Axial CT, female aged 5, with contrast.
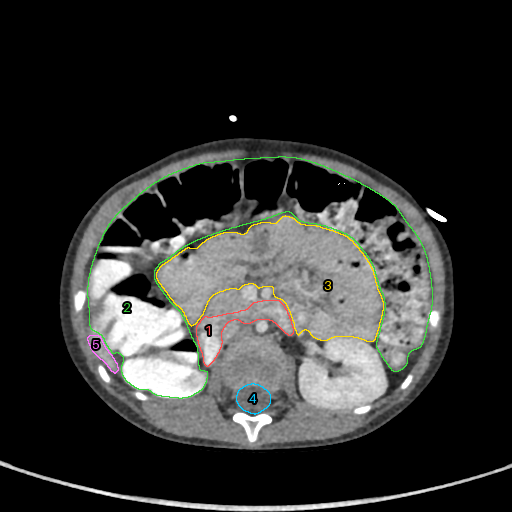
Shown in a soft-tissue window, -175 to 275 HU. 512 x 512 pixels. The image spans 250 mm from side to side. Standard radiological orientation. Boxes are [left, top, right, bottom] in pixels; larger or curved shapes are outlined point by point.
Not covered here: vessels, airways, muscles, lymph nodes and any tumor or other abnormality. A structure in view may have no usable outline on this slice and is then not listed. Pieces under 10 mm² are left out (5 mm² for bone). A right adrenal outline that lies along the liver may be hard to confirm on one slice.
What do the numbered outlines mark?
1: duodenum
2: large intestine
3: small intestine
4: spinal canal
5: liver
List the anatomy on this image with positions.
Liver: outline 89,335 100,336 105,347 117,363 118,370 115,373 111,371 107,365 92,351 87,340 87,337; 1.3 cm²
Large intestine: outline 278,156 301,158 335,170 369,187 396,206 419,238 429,266 432,305 421,346 408,354 402,369 391,370 376,347 385,303 370,260 345,233 300,221 286,211 198,239 158,265 154,278 181,312 197,346 199,368 207,371 207,378 201,390 182,398 156,395 147,389 134,387 122,375 123,357 117,352 112,353 102,336 89,325 88,277 108,224 139,193 173,172 203,162; 86.6 cm²
Small intestine: outline 285,215 301,224 316,225 343,234 363,253 373,270 383,301 373,341 352,336 320,340 305,329 298,335 286,304 274,296 273,288 258,288 252,283 214,294 203,314 191,326 158,282 156,272 159,267 185,248 196,248 206,239 223,232 243,234 253,224 275,223; 40.9 cm²
Duodenum: outline 262,300 279,300 284,305 291,320 293,333 288,335 268,319 257,319 250,323 243,323 237,319 231,320 221,332 222,343 219,352 214,360 206,366 203,362 196,336 196,326 200,320 204,316 211,317 244,310 253,302; 5.5 cm²
Pancreas: outline 229,290 236,290 245,302 245,306 232,311 208,315 206,311 210,301 216,295; 1.6 cm²
Spinal canal: outline 251,383 262,386 270,394 269,405 260,412 255,414 243,410 236,401 236,395 238,390 243,386
Left kidney: outline 335,338 360,340 375,351 386,382 382,394 363,405 345,409 320,407 303,397 298,382 301,364 317,362 330,377 345,376 349,373 349,369 325,348 326,344; 10.4 cm²
Bones: [74, 292, 84, 309]; [99, 368, 108, 380]; outline 238,413 243,413 249,416 266,414 270,418 270,421 259,429 254,440 250,440 243,426 234,419 234,416; [357, 406, 368, 412]; [430, 312, 438, 324]
Skin surface: outline 265,138 316,144 351,156 394,181 433,215 447,245 453,270 453,326 449,345 439,368 421,393 386,423 356,439 320,447 290,448 228,448 168,441 140,429 115,412 89,386 72,361 59,316 64,257 86,213 105,192 124,178 173,152 197,144 224,139